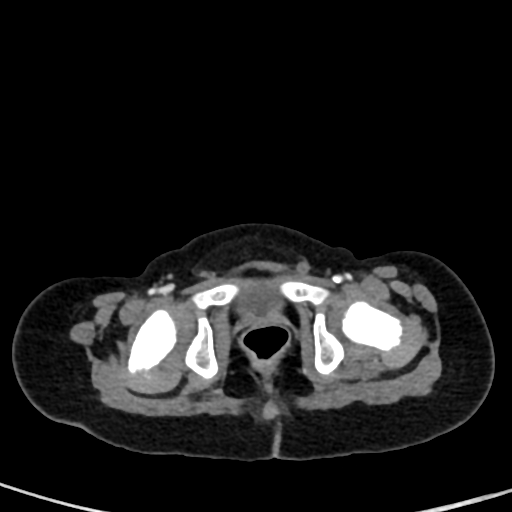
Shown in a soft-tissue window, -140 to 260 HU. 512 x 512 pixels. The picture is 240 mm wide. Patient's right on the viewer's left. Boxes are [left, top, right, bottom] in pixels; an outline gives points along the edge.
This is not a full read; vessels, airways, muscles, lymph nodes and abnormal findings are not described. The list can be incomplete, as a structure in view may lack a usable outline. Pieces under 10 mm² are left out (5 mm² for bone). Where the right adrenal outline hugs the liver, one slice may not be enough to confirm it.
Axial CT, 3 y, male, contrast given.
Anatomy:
[{"structure": "urinary bladder", "location": ["[235, 280, 283, 319]"]},
{"structure": "rectum", "location": ["[240, 324, 290, 380]"]},
{"structure": "right proximal femur", "location": ["[128, 311, 173, 372]"]},
{"structure": "left proximal femur", "location": ["[343, 302, 402, 349]"]},
{"structure": "other bones", "location": ["[185, 317, 217, 378]", "[194, 285, 237, 308]", "[282, 282, 326, 304]", "[314, 313, 343, 374]"]},
{"structure": "skin surface", "location": ["outline 250,223 291,228 363,256 394,251 420,252 449,267 475,299 493,345 493,378 477,410 448,433 396,451 304,462 237,462 149,455 120,449 47,417 28,400 14,372 12,342 23,311 40,292 70,278 130,275 160,255 202,234"]}]